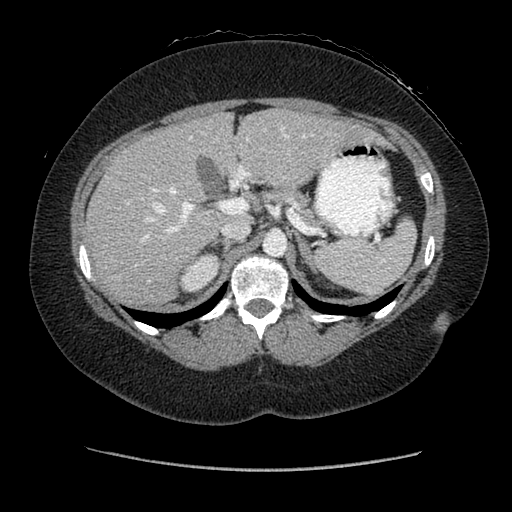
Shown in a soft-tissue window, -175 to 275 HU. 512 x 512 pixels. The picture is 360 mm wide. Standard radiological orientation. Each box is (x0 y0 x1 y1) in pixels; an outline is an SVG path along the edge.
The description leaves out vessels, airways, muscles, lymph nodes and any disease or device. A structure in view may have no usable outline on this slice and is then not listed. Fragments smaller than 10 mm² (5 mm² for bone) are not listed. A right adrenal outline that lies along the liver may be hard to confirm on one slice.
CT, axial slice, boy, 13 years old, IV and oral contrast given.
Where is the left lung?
Outline M295 284H297L309 297L318 302H322L325 304H336L347 308L370 304L392 291H396V293L394 297L382 307L378 309H373L371 311L359 315H353L351 313H325L315 309L303 299L296 292L294 288Z; 4.5 cm².
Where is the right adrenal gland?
Outline M220 238L230 240H246L244 242H237L232 244L222 258L221 257L224 250L223 242L219 241L213 245H210Z; 1.1 cm².
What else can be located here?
Liver: outline M271 108L356 123L376 132L397 149L362 140L346 142L331 151L305 183L293 188L273 187L239 161L228 174H224L209 154L199 151L193 157L192 172L205 197L201 203L222 214L247 213L253 220H233L223 224L217 236L181 269L178 291L172 299L158 305H136L113 295L103 285L96 270L86 220L92 195L114 158L144 136L219 112L233 113L235 133L244 116Z; 128.9 cm²
Right lung: outline M221 288H223L224 290L222 295L208 311L196 317L186 319L170 327H157L155 325L145 323L143 321L138 320L131 313V311L135 310L138 312H151L153 314H181L183 312L193 310L207 302Z; 4.9 cm²
Right kidney: outline M205 254L215 255L219 259V267L215 277L208 284L196 291H183L179 283L180 276L183 270L193 260Z; 5.4 cm²
Gallbladder: outline M198 154H205L209 156L218 167L224 179L225 190L223 194L217 199H212L208 197L202 191L196 179L194 172V161Z; 5.1 cm²
Duodenum: outline M239 163L244 165L253 175L261 179L262 181L260 183H254L244 180L239 184L238 189L236 191L231 192L228 186V179L235 167Z; 2.5 cm²
Spinal canal: outline M255 299H263L268 302L270 308L266 314L257 316L250 312L248 309L249 303Z
Pancreas: outline M272 190L299 191L304 196L307 206L312 211L313 215L321 226L313 227L305 223L301 218L300 206L296 201H291L287 203L276 202L272 196Z; 3.5 cm²
Left adrenal gland: outline M294 230L297 231L308 244L312 256V263L317 272L316 273L312 271L303 259L298 247Z; 1.8 cm²
Spleen: outline M403 215L411 217L417 232L412 258L405 271L380 293L366 295L344 287L327 278L316 267L313 256L318 246L342 238L362 239L377 244L394 233L396 224Z; 23.7 cm²
Stomach: outline M351 143H366L377 148L386 158L391 173L394 210L389 219L367 237L336 235L319 220L313 209L316 186L326 160L334 151Z; 30.7 cm²
Bones: outline M81 246L84 247L89 262V278L85 275L80 266L79 253Z; (135 322 157 335); outline M225 298L229 301V303L220 315L210 319H201Z; outline M255 256L268 262L279 264L287 275V288L284 301L280 306L279 315L273 323H269L264 328L260 338L251 324H245L242 321L238 312L239 306L236 303V297L232 290V279L244 266H249Z with a hole M255 297H264L276 307L262 318H257L243 308L245 303Z; (312 315 343 321); (375 301 395 318); (420 173 432 191); outline M431 236L434 241L433 255L430 262L426 264L424 259L425 249L428 240Z
Skin surface: outline M241 38L298 40L332 48L361 58L402 80L450 134L465 159L483 203L489 253L483 281L473 303L449 329L429 364L400 390L373 403L322 417L294 419L266 414L231 425L200 427L162 417L122 399L89 378L66 358L48 332L34 301L29 274L30 247L38 199L54 160L109 90L135 70L172 52Z